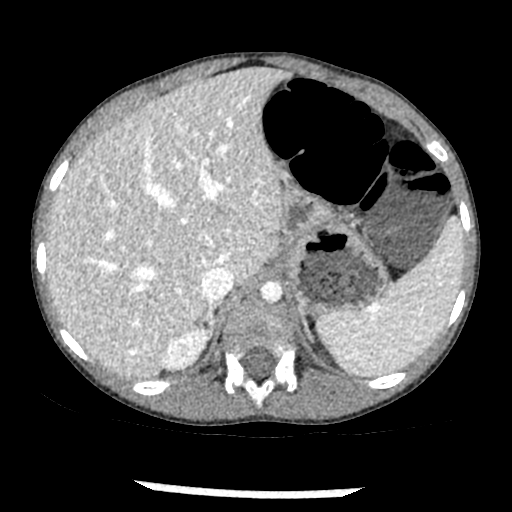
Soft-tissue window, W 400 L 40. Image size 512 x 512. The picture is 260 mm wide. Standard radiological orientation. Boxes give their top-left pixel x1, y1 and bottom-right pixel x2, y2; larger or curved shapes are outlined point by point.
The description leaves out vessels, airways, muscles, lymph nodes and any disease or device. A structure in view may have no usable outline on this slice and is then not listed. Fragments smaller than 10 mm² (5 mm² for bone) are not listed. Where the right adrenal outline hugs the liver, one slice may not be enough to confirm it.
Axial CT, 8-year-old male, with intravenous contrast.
Anatomy:
| Organ or tissue | Where |
|---|---|
| Liver | outline [245, 68, 274, 68, 291, 73, 269, 88, 258, 114, 261, 138, 277, 171, 281, 190, 277, 250, 241, 284, 226, 267, 209, 270, 200, 281, 205, 301, 202, 309, 191, 324, 162, 346, 157, 369, 144, 376, 118, 371, 100, 361, 75, 339, 60, 318, 53, 300, 47, 236, 58, 189, 77, 157, 130, 114, 174, 90]; area 125.4 cm² |
| Right kidney | outline [197, 325, 203, 325, 206, 329, 206, 343, 197, 359, 189, 366, 178, 370, 169, 370, 162, 367, 159, 364, 159, 359, 165, 346, 183, 331]; area 3.8 cm² |
| Right adrenal | x1=198 y1=307 x2=213 y2=338 |
| Vertebral canal | outline [253, 346, 263, 346, 273, 351, 276, 356, 276, 361, 270, 370, 263, 373, 255, 373, 249, 371, 242, 364, 242, 353, 246, 349] |
| Large bowel | outline [293, 77, 314, 78, 362, 100, 382, 118, 391, 141, 402, 138, 415, 141, 449, 178, 452, 186, 449, 212, 432, 246, 410, 267, 403, 269, 390, 264, 370, 239, 360, 212, 332, 205, 302, 189, 286, 165, 269, 149, 261, 129, 262, 105, 277, 84]; area 52.1 cm² |
| Stomach | outline [286, 186, 304, 192, 329, 208, 332, 212, 330, 222, 352, 231, 381, 261, 387, 279, 373, 301, 321, 315, 310, 315, 299, 307, 286, 262, 303, 234, 285, 234, 282, 231]; area 22.0 cm² |
| Left adrenal | outline [298, 310, 300, 310, 305, 317, 307, 325, 313, 336, 315, 342, 314, 343, 310, 342, 304, 331] |
| Spleen | outline [451, 216, 455, 216, 461, 226, 462, 268, 453, 303, 438, 333, 418, 356, 394, 371, 375, 376, 357, 376, 347, 372, 322, 343, 316, 321, 341, 311, 378, 311, 385, 291, 432, 250]; area 27.8 cm² |
| Bone | x1=36 y1=243 x2=46 y2=273; x1=50 y1=161 x2=67 y2=190; x1=60 y1=330 x2=87 y2=359; outline [143, 381, 163, 381, 167, 382, 168, 385, 159, 393, 145, 395, 137, 392, 133, 388, 137, 383]; outline [226, 354, 233, 354, 235, 356, 239, 354, 240, 355, 237, 358, 237, 361, 243, 369, 242, 382, 238, 385, 234, 383, 231, 385, 233, 390, 232, 393, 229, 393, 226, 389, 226, 379, 228, 376]; x1=245 y1=380 x2=273 y2=403; outline [279, 346, 285, 352, 289, 350, 293, 351, 292, 372, 295, 377, 295, 387, 290, 391, 288, 390, 288, 383, 286, 381, 279, 381, 275, 374, 275, 368, 281, 359, 283, 353, 278, 349]; x1=369 y1=373 x2=404 y2=388; x1=427 y1=141 x2=447 y2=161; x1=449 y1=291 x2=464 y2=324; x1=460 y1=202 x2=470 y2=230 |
| Body surface (skin) | outline [260, 51, 299, 54, 375, 78, 404, 96, 437, 127, 463, 167, 475, 205, 479, 229, 479, 271, 475, 293, 457, 339, 435, 370, 408, 393, 369, 413, 327, 425, 256, 422, 201, 427, 173, 423, 137, 411, 103, 392, 77, 370, 54, 341, 40, 311, 32, 281, 30, 239, 34, 206, 46, 171, 62, 144, 82, 119, 107, 97, 142, 78, 191, 60, 223, 53] |